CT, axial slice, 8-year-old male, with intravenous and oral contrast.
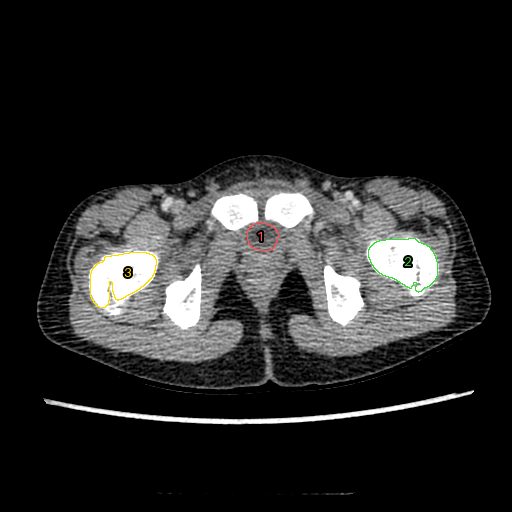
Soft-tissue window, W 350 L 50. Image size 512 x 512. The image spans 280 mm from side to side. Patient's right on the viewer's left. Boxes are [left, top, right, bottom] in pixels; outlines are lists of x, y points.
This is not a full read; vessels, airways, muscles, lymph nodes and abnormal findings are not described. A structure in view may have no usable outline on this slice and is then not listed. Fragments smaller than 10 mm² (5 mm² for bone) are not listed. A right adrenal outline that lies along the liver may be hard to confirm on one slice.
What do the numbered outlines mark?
1: bladder
2: upper left femur
3: upper right femur
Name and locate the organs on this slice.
- Bladder: [247, 222, 278, 250]
- Upper right femur: outline 129,252 146,252 155,257 156,265 152,277 139,289 118,300 114,297 110,281 108,304 105,307 97,306 90,296 90,273 92,268 101,262 105,256
- Upper left femur: outline 394,238 415,238 429,246 433,251 437,261 437,276 429,286 421,291 415,290 415,282 409,288 391,277 382,275 371,264 368,257 369,247 376,241
- Remaining bones: [163, 266, 201, 329]; [212, 194, 257, 230]; [265, 193, 311, 227]; [323, 266, 363, 325]; [409, 288, 419, 296]
- Body surface (skin): outline 256,154 288,158 341,176 411,176 442,189 465,218 487,276 490,302 483,320 469,331 410,361 362,379 331,385 261,385 223,390 177,387 135,377 68,351 43,333 37,317 40,286 60,228 77,204 106,188 178,182 230,158